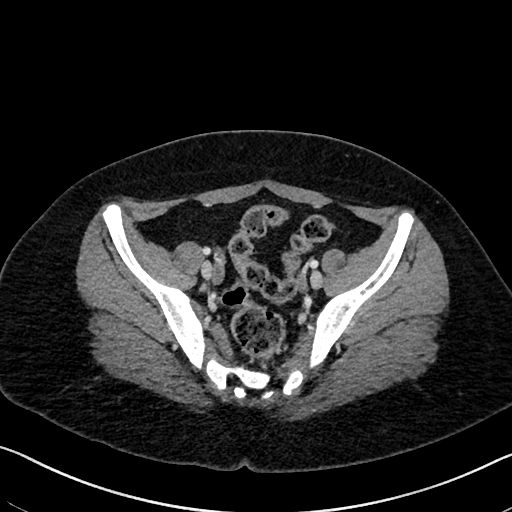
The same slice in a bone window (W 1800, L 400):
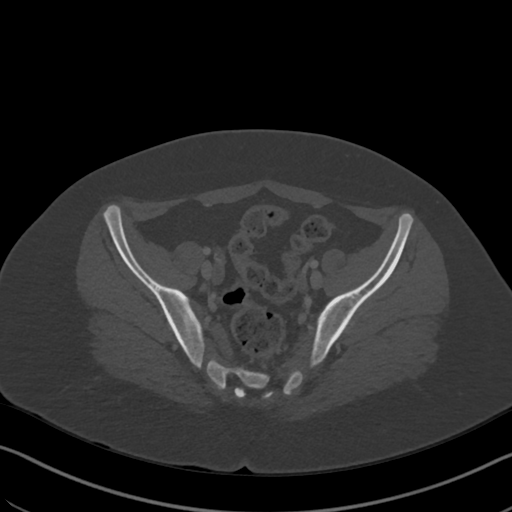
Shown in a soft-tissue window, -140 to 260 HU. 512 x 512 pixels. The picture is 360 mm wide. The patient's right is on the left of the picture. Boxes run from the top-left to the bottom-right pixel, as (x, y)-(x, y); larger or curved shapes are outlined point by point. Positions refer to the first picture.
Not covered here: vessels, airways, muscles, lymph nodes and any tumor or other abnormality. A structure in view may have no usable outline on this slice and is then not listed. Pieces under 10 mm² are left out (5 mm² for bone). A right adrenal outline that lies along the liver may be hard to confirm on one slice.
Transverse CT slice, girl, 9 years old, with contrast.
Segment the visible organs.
The gonads (ovaries) are at outline (216, 261) (222, 265) (224, 271) (222, 281) (216, 285) (212, 282) (213, 264); (297, 274)-(307, 293). Large intestine: outline (257, 204) (276, 206) (289, 212) (289, 218) (282, 224) (268, 226) (263, 236) (249, 239) (257, 250) (250, 258) (265, 266) (280, 280) (287, 277) (281, 254) (292, 249) (290, 235) (300, 234) (300, 225) (309, 215) (325, 216) (335, 228) (331, 229) (326, 240) (315, 242) (310, 251) (300, 256) (302, 261) (296, 274) (297, 290) (290, 300) (275, 305) (259, 291) (251, 291) (249, 293) (253, 303) (237, 309) (228, 308) (215, 301) (218, 293) (231, 285) (239, 275) (230, 258) (228, 243) (242, 229) (240, 221) (246, 210). The rectum is at outline (247, 305) (258, 305) (269, 308) (279, 313) (283, 318) (286, 326) (285, 336) (279, 349) (274, 354) (267, 357) (253, 357) (247, 354) (234, 339) (230, 325) (232, 317) (237, 311). Bones: outline (113, 204) (120, 209) (127, 243) (141, 268) (158, 283) (177, 288) (188, 298) (201, 325) (204, 347) (200, 367) (190, 360) (176, 339) (154, 294) (131, 271) (116, 249) (103, 216) (108, 206); outline (210, 360) (214, 360) (226, 368) (241, 368) (250, 372) (265, 374) (268, 376) (268, 380) (262, 387) (251, 387) (247, 385) (236, 373) (230, 371) (225, 375) (225, 387) (221, 389) (208, 375) (206, 369) (208, 362); (234, 388)-(245, 397); (264, 392)-(272, 397); outline (295, 371) (300, 372) (302, 376) (301, 381) (296, 387) (294, 387) (290, 391) (290, 393) (286, 394) (284, 393) (284, 386) (290, 375); outline (403, 213) (410, 214) (413, 221) (394, 270) (386, 281) (354, 312) (325, 357) (312, 366) (310, 364) (311, 353) (320, 313) (334, 297) (357, 287) (379, 267) (397, 231) (398, 219). Skin surface: outline (226, 130) (284, 130) (337, 138) (395, 162) (440, 193) (474, 234) (511, 289) (511, 407) (449, 439) (398, 457) (333, 471) (266, 475) (247, 469) (213, 471) (193, 465) (164, 465) (132, 457) (68, 433) (2, 396) (0, 268) (21, 236) (63, 192) (92, 172) (173, 140).